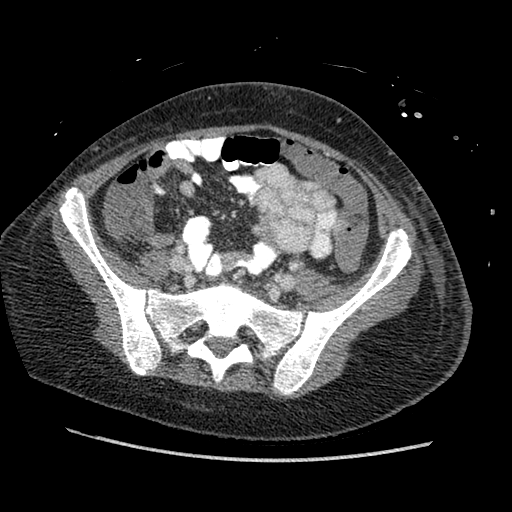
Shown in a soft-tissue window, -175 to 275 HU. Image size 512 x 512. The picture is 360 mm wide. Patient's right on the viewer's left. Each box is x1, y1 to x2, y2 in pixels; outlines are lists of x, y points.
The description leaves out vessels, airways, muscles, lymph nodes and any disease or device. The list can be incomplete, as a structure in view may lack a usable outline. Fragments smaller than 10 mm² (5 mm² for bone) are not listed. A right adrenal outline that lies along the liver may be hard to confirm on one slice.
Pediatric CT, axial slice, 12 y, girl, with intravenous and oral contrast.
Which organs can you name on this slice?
Large intestine and small intestine.
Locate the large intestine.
Outline [155, 147, 161, 147, 167, 152, 169, 167, 150, 182, 152, 228, 157, 234, 171, 235, 173, 241, 165, 247, 142, 240, 126, 245, 120, 244, 109, 235, 105, 226, 106, 192, 112, 179, 124, 167]; outline [285, 138, 310, 146, 334, 158, 362, 184, 367, 197, 369, 223, 361, 259, 354, 271, 343, 270, 338, 265, 334, 252, 334, 243, 350, 221, 350, 214, 331, 189, 298, 173, 284, 155]; about 42.2 cm² on this slice.
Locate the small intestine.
At x1=152 y1=182 x2=166 y2=195; outline [231, 134, 281, 138, 282, 153, 278, 163, 296, 178, 315, 183, 335, 197, 332, 250, 324, 260, 308, 253, 297, 253, 278, 257, 258, 275, 249, 273, 243, 266, 215, 277, 194, 272, 188, 246, 181, 239, 182, 228, 190, 217, 206, 215, 210, 218, 211, 230, 207, 240, 216, 252, 249, 252, 256, 242, 256, 237, 248, 229, 259, 221, 258, 213, 249, 207, 244, 196, 236, 192, 228, 177, 264, 166, 240, 165, 228, 171, 219, 160, 210, 162, 197, 156, 192, 166, 202, 176, 203, 184, 196, 185, 195, 195, 188, 197, 177, 188, 178, 183, 187, 177, 172, 163, 165, 145, 176, 139]; about 67.6 cm² on this slice.
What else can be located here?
Skeleton: outline [73, 187, 83, 196, 90, 231, 100, 255, 124, 283, 136, 289, 151, 289, 173, 296, 228, 285, 276, 309, 300, 312, 299, 333, 265, 357, 263, 354, 269, 344, 263, 342, 248, 325, 240, 325, 233, 337, 208, 337, 208, 323, 204, 319, 194, 320, 177, 333, 184, 346, 204, 337, 204, 345, 219, 361, 241, 344, 245, 344, 251, 354, 250, 362, 232, 363, 217, 381, 206, 360, 191, 356, 186, 347, 179, 352, 173, 351, 146, 313, 145, 318, 159, 346, 159, 359, 144, 374, 135, 372, 124, 351, 115, 299, 63, 221, 60, 208, 66, 201, 67, 191] with a hole [146, 291, 149, 295, 149, 305, 145, 309]; outline [399, 229, 406, 234, 411, 252, 405, 265, 394, 278, 357, 307, 336, 328, 322, 348, 307, 379, 290, 393, 281, 391, 274, 385, 277, 367, 288, 350, 301, 337, 308, 312, 330, 311, 353, 297, 377, 267, 390, 234]
Outer skin contour: outline [230, 82, 295, 86, 341, 103, 364, 120, 405, 164, 441, 220, 471, 304, 469, 339, 454, 372, 422, 400, 393, 417, 350, 433, 309, 441, 221, 439, 171, 429, 85, 401, 38, 382, 24, 363, 1, 294, 1, 233, 81, 152, 115, 127, 184, 92]